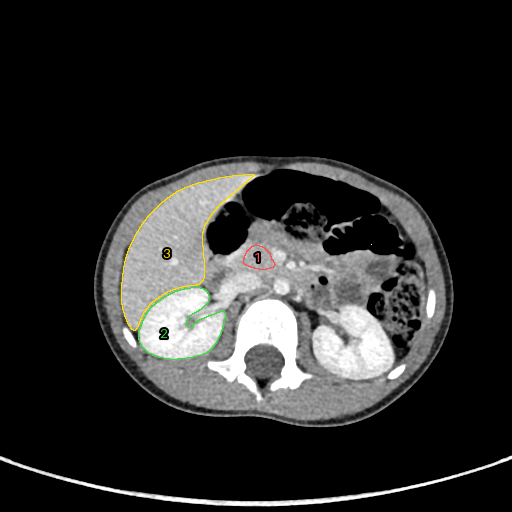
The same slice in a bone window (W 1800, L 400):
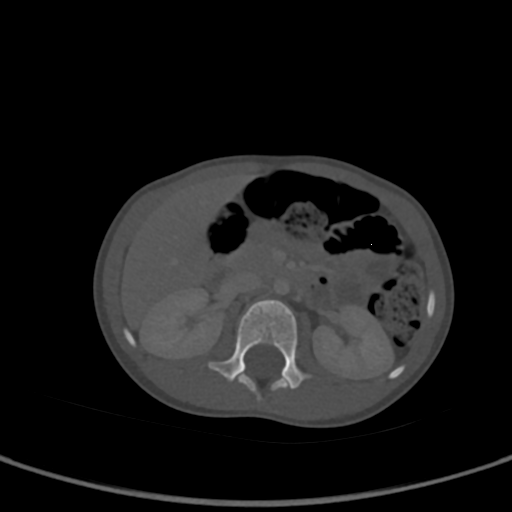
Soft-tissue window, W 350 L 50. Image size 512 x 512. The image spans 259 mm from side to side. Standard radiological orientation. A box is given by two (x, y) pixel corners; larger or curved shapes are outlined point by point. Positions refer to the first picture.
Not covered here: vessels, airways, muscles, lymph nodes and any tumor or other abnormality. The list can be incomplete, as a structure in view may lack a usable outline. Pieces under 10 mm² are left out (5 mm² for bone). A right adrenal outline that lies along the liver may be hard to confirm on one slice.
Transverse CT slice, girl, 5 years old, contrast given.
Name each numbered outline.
1: pancreas
2: right kidney
3: liver
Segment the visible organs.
- Liver: outline (244, 174) (254, 175) (216, 208) (204, 226) (203, 280) (196, 285) (173, 289) (157, 298) (143, 313) (137, 328) (131, 329) (122, 309) (121, 282) (128, 248) (143, 221) (162, 201) (184, 187)
- Right kidney: outline (190, 287) (205, 289) (209, 299) (201, 309) (188, 317) (186, 324) (189, 327) (208, 315) (222, 310) (225, 312) (223, 327) (216, 343) (206, 353) (187, 358) (169, 359) (148, 353) (138, 339) (138, 330) (146, 312) (164, 296)
- Large intestine: outline (279, 168) (300, 169) (342, 180) (379, 197) (381, 207) (376, 213) (334, 225) (319, 244) (295, 241) (274, 223) (255, 219) (244, 243) (207, 274) (204, 234) (213, 215) (253, 178); outline (408, 244) (416, 249) (424, 268) (425, 306) (423, 321) (416, 337) (409, 348) (398, 355) (377, 318) (366, 308) (365, 302) (371, 291) (402, 258)
- Duodenum: outline (225, 260) (236, 261) (249, 268) (257, 270) (268, 270) (277, 266) (290, 270) (306, 269) (308, 271) (308, 279) (303, 283) (297, 283) (282, 276) (264, 275) (241, 269) (231, 275) (216, 292) (212, 292) (206, 288) (205, 282) (216, 267)
- Pancreas: outline (253, 245) (262, 246) (270, 253) (271, 258) (275, 264) (273, 267) (259, 269) (250, 267) (242, 262) (246, 251)
- Spinal canal: outline (261, 344) (267, 344) (275, 347) (283, 357) (283, 364) (279, 371) (274, 375) (258, 375) (254, 373) (246, 363) (246, 353) (252, 347)
- Small intestine: outline (379, 213) (393, 220) (406, 240) (399, 260) (366, 295) (362, 305) (325, 309) (308, 307) (304, 301) (306, 283) (314, 273) (332, 273) (333, 268) (324, 262) (310, 264) (291, 258) (281, 248) (249, 240) (252, 224) (264, 220) (289, 240) (319, 246) (334, 227)
- Left kidney: outline (346, 306) (358, 306) (367, 310) (389, 340) (394, 358) (391, 367) (384, 373) (369, 378) (350, 379) (330, 372) (317, 361) (312, 338) (314, 330) (319, 325) (329, 326) (346, 342) (350, 339) (339, 322) (339, 314)
- Bones: (124, 330)-(134, 345); outline (261, 300) (278, 300) (288, 307) (295, 319) (297, 333) (295, 364) (306, 377) (294, 388) (272, 387) (282, 374) (285, 360) (282, 353) (271, 343) (258, 343) (245, 353) (244, 372) (253, 382) (254, 391) (236, 379) (227, 379) (209, 366) (211, 362) (224, 361) (233, 354) (242, 316) (252, 304); (389, 366)-(403, 378); (426, 293)-(435, 315)
- Skin surface: outline (230, 156) (317, 157) (342, 162) (402, 189) (431, 220) (451, 272) (453, 305) (449, 327) (441, 347) (424, 373) (399, 398) (377, 413) (353, 423) (329, 427) (294, 425) (260, 417) (190, 413) (148, 393) (126, 372) (112, 352) (96, 312) (94, 273) (103, 240) (115, 217) (144, 186) (200, 162)